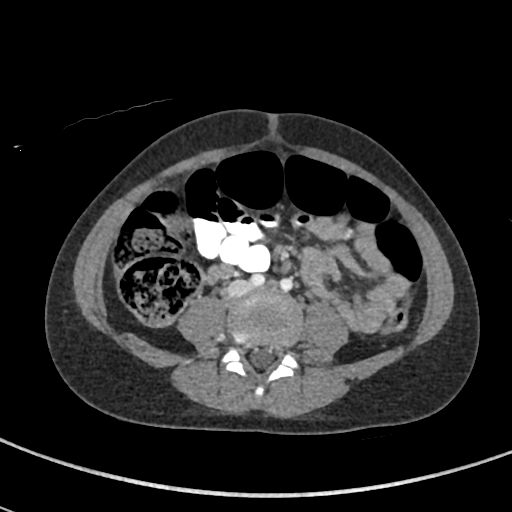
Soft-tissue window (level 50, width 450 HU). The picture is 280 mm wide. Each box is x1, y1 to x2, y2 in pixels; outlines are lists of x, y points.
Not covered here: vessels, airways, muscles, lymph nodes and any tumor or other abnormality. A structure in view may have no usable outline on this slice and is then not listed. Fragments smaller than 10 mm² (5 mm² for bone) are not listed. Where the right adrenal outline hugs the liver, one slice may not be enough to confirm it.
Axial CT image, male aged 6, contrast given.
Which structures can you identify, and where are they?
The small intestine is at outline [205, 165, 212, 166, 217, 191, 224, 198, 253, 214, 268, 211, 279, 215, 278, 226, 258, 226, 262, 234, 258, 243, 265, 245, 270, 255, 270, 263, 265, 270, 244, 271, 234, 263, 223, 260, 219, 254, 206, 258, 198, 252, 195, 226, 187, 213, 182, 183, 193, 170]; outline [353, 173, 368, 179, 390, 196, 389, 215, 372, 226, 373, 246, 392, 271, 408, 283, 391, 313, 370, 334, 352, 331, 336, 307, 302, 281, 303, 248, 321, 248, 323, 245, 311, 231, 290, 223, 295, 213, 318, 218, 340, 214, 346, 206, 348, 181] with a hole [338, 259, 353, 273, 377, 281, 367, 291, 364, 300, 355, 293, 352, 300, 347, 301, 338, 290, 330, 291, 325, 286, 326, 275, 334, 281, 342, 276, 336, 263]. The large intestine is at outline [157, 187, 171, 188, 181, 195, 185, 214, 193, 226, 193, 239, 184, 256, 205, 274, 205, 280, 193, 299, 165, 327, 142, 323, 123, 304, 111, 258, 111, 247, 125, 215, 142, 196]; outline [254, 150, 274, 152, 283, 164, 295, 153, 343, 170, 347, 174, 343, 206, 327, 216, 306, 213, 293, 204, 285, 185, 280, 201, 263, 210, 246, 207, 225, 196, 216, 181, 216, 165, 227, 156]; outline [387, 218, 399, 220, 411, 230, 423, 256, 423, 270, 405, 328, 402, 331, 382, 336, 379, 333, 382, 324, 395, 312, 410, 286, 410, 282, 393, 270, 388, 260, 376, 247, 374, 227]. Skeleton at x1=223 y1=350 x2=244 y2=375; outline [287, 355, 289, 355, 296, 363, 296, 366, 291, 369, 293, 373, 289, 376, 282, 376, 271, 380, 269, 379, 270, 375, 282, 363, 282, 360]. Outer skin contour: outline [233, 109, 312, 114, 350, 126, 389, 151, 438, 208, 467, 261, 479, 314, 479, 340, 472, 369, 458, 393, 441, 409, 402, 425, 330, 435, 158, 428, 126, 423, 105, 415, 82, 400, 61, 377, 48, 348, 44, 314, 52, 268, 68, 232, 106, 184, 156, 139, 196, 118].